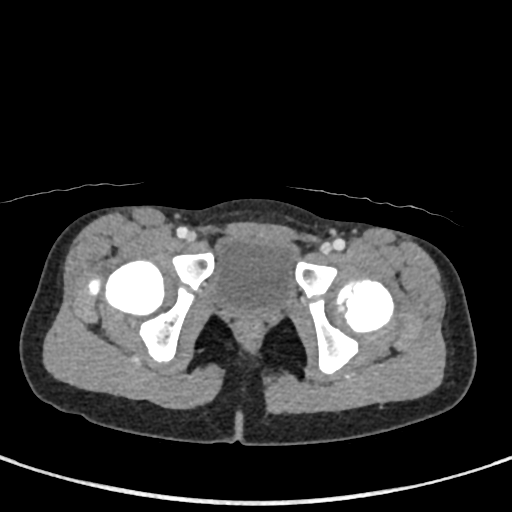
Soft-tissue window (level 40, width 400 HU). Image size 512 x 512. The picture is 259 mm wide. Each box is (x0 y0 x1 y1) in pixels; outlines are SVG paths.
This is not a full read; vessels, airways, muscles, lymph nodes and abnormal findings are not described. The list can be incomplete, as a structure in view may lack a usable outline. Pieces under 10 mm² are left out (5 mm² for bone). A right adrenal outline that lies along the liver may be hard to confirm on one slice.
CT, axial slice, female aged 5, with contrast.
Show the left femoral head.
Outline M357 279H372L381 282L387 288L393 301V312L389 320L371 332L353 331L336 308V297L340 288L344 284Z.
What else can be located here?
- Urinary bladder: outline M223 236L290 244L298 248L293 271V302L289 307L250 309L226 307L213 302L211 286L216 270L217 243Z
- Rectum: outline M234 319H254L260 320L264 323L261 332L251 345H247L244 343L239 336L232 322Z
- Right femoral head: (88 278 101 295); outline M134 260L151 262L158 269L164 281V293L161 304L146 315L129 313L112 306L107 302L104 293L108 276L118 267Z
- Other bones: outline M180 289H184L188 292L192 296V300L181 324L173 356L167 361H159L149 353L140 334V328L148 320L169 311L176 303Z; outline M204 253H208L213 257V269L211 273L202 280L196 288H193L180 278L173 264V260L177 256Z; outline M300 262L320 266H327L335 270V275L324 292L319 295L312 296L306 294L296 279V267Z; outline M318 300L323 302V310L328 323L354 340L357 344L356 352L341 367L331 373L324 372L319 365L318 337L310 311L311 304Z
- Skin surface: outline M249 198L279 200L327 218L392 228L421 238L441 251L461 281L475 339V372L459 402L436 417L374 437L314 447L255 449L233 444L185 445L128 435L56 409L35 394L22 370L20 334L46 258L54 242L72 222L89 212L112 206L203 208Z